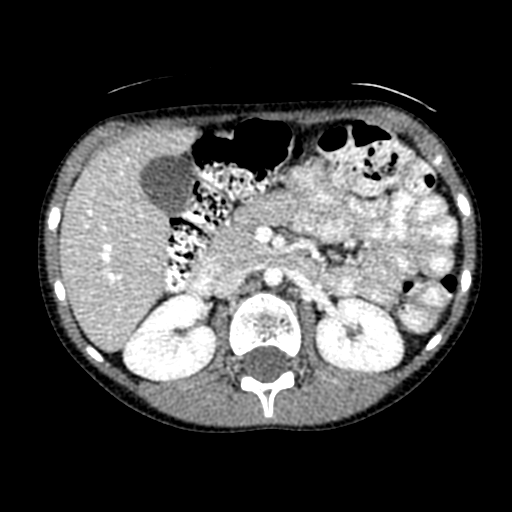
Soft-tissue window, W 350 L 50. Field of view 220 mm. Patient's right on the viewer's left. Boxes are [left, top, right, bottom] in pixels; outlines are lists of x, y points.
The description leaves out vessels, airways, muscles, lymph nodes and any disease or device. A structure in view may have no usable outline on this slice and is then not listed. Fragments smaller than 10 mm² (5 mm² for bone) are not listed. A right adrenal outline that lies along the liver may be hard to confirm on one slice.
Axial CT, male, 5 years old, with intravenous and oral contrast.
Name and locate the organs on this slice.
| Organ or tissue | Where |
|---|---|
| Liver | outline 185,125 196,128 194,140 180,153 161,153 148,158 135,177 144,198 163,214 166,221 160,293 121,345 115,351 106,351 81,328 63,282 60,238 66,199 86,165 110,145 139,132 |
| Right kidney | outline 179,295 193,295 203,304 206,320 217,338 215,354 204,367 185,377 167,381 144,378 125,365 124,350 146,317 166,300 |
| Gallbladder | [139, 156, 192, 209] |
| Large intestine | outline 256,116 281,118 291,123 303,142 303,154 283,166 266,191 240,209 210,238 185,289 171,293 164,285 164,249 168,224 184,209 193,184 194,167 187,156 188,151 206,126; outline 349,118 371,120 399,134 430,164 437,179 436,189 426,196 384,192 372,197 357,197 338,187 329,166 316,151 315,139 326,124; outline 413,272 419,272 430,277 452,274 457,281 455,291 440,325 426,340 412,339 405,335 396,319 399,283 404,276 |
| Duodenum | outline 210,255 219,256 225,262 226,268 218,274 210,295 206,298 198,293 192,292 190,287 199,268 204,260 |
| Pancreas | [220, 224, 256, 262] |
| Small intestine | outline 304,160 321,161 333,184 353,198 442,195 459,228 453,264 437,273 419,266 408,269 397,279 394,296 387,307 366,296 331,291 319,281 321,274 341,267 360,266 367,258 361,239 329,243 290,228 243,216 247,207 275,190 288,170 |
| Spinal canal | [244, 346, 287, 381] |
| Left kidney | outline 344,297 370,302 391,317 403,340 403,355 396,365 381,371 362,372 336,367 321,356 316,347 316,327 322,318 335,311 338,300 |
| Skeleton | [48, 207, 59, 229]; [55, 281, 65, 300]; [87, 347, 101, 361]; outline 257,294 268,294 290,307 300,334 299,348 294,355 292,356 271,344 257,345 241,355 234,352 229,338 234,316 243,302; outline 286,372 292,373 294,382 293,385 287,388 280,389 275,394 272,404 272,414 267,417 264,414 264,408 258,395 253,391 244,390 241,387 241,381 244,377 251,377 261,383 272,383; [426, 334, 441, 349]; [434, 156, 441, 164]; [457, 194, 469, 215]; [461, 270, 470, 291] |
| Outer skin contour | outline 353,97 394,102 424,119 452,151 477,201 482,231 479,290 463,331 436,368 412,391 378,413 342,427 315,431 189,431 135,411 98,384 58,338 44,305 38,277 37,237 42,201 58,164 72,144 98,121 124,112 184,104 270,104 |